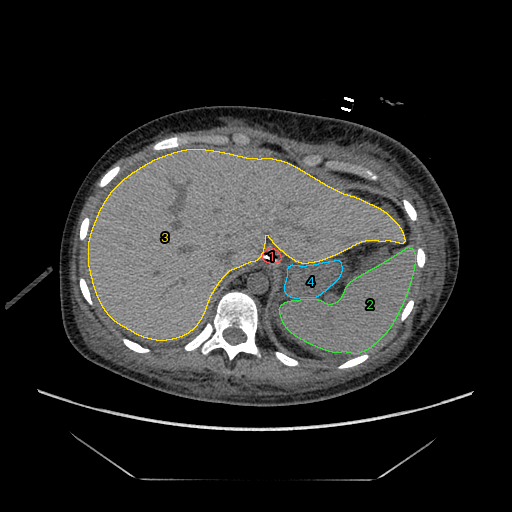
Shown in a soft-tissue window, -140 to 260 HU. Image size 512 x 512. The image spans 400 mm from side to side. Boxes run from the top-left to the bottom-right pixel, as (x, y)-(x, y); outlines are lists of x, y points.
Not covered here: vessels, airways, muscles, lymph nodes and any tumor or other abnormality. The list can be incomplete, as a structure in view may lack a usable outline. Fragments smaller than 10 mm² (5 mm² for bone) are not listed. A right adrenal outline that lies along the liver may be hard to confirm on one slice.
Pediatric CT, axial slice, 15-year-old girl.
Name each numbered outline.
1: esophagus
2: spleen
3: liver
4: stomach
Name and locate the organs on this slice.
The liver is at outline (186, 149) (287, 162) (326, 185) (386, 212) (401, 228) (405, 241) (366, 240) (325, 259) (301, 263) (286, 255) (266, 235) (261, 256) (230, 270) (221, 279) (192, 330) (166, 340) (138, 335) (114, 321) (96, 295) (88, 266) (90, 233) (104, 201) (124, 178) (154, 159). Spinal canal at (222, 327)-(245, 343). Esophagus: (262, 247)-(281, 263). Spleen: outline (407, 247) (415, 253) (407, 294) (390, 328) (368, 349) (359, 353) (328, 351) (295, 336) (283, 324) (278, 309) (284, 302) (318, 299) (334, 303) (350, 281). The stomach is at (284, 260)-(342, 298). Skeleton at (80, 219)-(89, 238); (80, 280)-(90, 301); (101, 168)-(118, 185); (124, 340)-(146, 352); (155, 138)-(177, 149); outline (231, 292) (245, 294) (255, 305) (257, 323) (254, 333) (254, 343) (257, 351) (255, 353) (240, 351) (231, 358) (222, 347) (213, 348) (205, 353) (203, 351) (203, 343) (194, 349) (186, 349) (186, 346) (208, 325) (212, 328) (209, 337) (215, 333) (214, 319) (218, 312) (218, 306) (222, 298) with a hole (233, 323) (236, 323) (247, 336) (244, 342) (237, 345) (230, 345) (222, 337) (223, 330); (276, 352)-(296, 365); outline (362, 355) (366, 356) (366, 358) (362, 362) (350, 367) (341, 366) (347, 361); (402, 301)-(413, 318); (404, 201)-(415, 219); (417, 249)-(425, 266). The outer skin contour is at outline (206, 106) (271, 108) (348, 120) (396, 140) (427, 168) (455, 224) (459, 246) (457, 274) (439, 315) (413, 352) (394, 370) (361, 389) (323, 401) (274, 407) (229, 405) (179, 397) (136, 383) (90, 361) (72, 344) (62, 320) (58, 264) (66, 219) (80, 186) (101, 156) (131, 131) (162, 116).